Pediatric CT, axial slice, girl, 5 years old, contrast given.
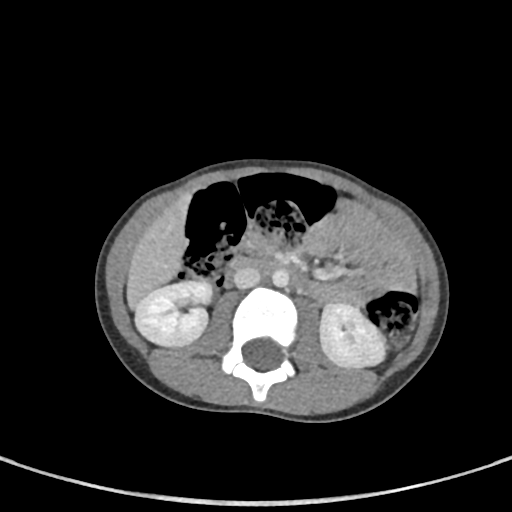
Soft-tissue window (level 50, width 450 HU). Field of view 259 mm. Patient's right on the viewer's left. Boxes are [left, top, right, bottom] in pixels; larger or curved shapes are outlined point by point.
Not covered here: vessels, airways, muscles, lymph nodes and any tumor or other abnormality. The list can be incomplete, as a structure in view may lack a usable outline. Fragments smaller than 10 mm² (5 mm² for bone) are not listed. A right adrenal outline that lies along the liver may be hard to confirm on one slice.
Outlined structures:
Liver: outline 188,191 191,193 183,216 176,269 166,281 143,294 133,309 130,309 126,298 126,281 136,245 149,224 169,204; about 9.5 cm² on this slice
Right kidney: outline 192,281 208,282 212,288 211,298 203,302 196,296 188,296 177,304 177,309 183,314 193,308 203,308 208,316 208,324 203,334 195,341 183,346 164,346 146,339 137,329 134,320 136,307 141,299 157,288; about 9.6 cm² on this slice
Large intestine: outline 260,171 292,172 321,180 338,190 340,201 292,251 282,251 259,232 251,231 242,248 230,259 219,287 207,280 173,280 180,261 186,209 192,194 211,182; [364, 289, 419, 352]; about 35.0 cm² on this slice
Duodenum: outline 237,256 245,256 257,260 276,262 293,266 301,270 308,276 307,285 301,288 294,285 292,283 289,272 282,267 276,269 271,274 271,277 269,279 265,279 260,275 256,269 244,266 239,268 233,274 232,280 234,287 228,289 224,286 226,274 231,261; about 3.0 cm² on this slice
Spinal canal: [243, 337, 282, 369]
Small intestine: [243, 232, 274, 259]; outline 343,197 369,209 403,242 415,267 417,293 391,287 367,299 361,306 337,300 322,303 303,293 313,279 336,281 342,276 363,276 366,273 363,266 351,263 339,252 330,258 298,252 311,230 339,207; about 20.4 cm² on this slice
Left kidney: outline 329,302 346,303 356,307 378,330 386,348 386,355 382,362 374,366 346,368 336,365 328,358 322,349 319,332 323,309; about 8.7 cm² on this slice
Skeleton: outline 257,288 266,288 286,296 296,312 293,338 289,344 282,345 264,335 249,339 241,346 243,362 256,372 275,370 285,361 293,370 285,379 272,384 261,401 254,397 250,385 245,380 226,372 222,366 224,357 233,343 236,311 242,301
Outer skin contour: outline 236,160 312,162 343,170 407,205 435,240 445,264 449,291 443,331 420,370 393,396 369,411 337,421 301,422 256,413 188,407 145,386 125,367 110,345 96,308 95,274 102,246 117,220 146,192 201,168